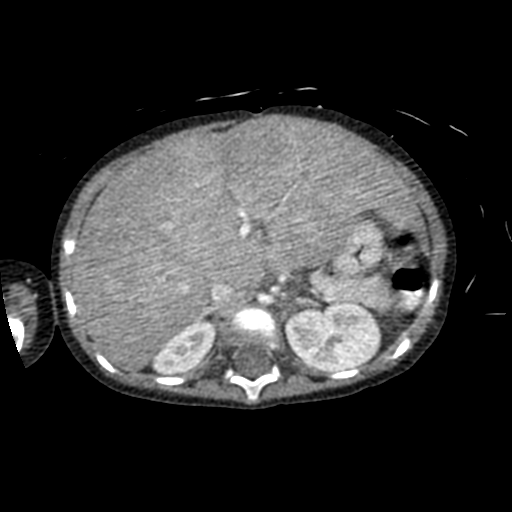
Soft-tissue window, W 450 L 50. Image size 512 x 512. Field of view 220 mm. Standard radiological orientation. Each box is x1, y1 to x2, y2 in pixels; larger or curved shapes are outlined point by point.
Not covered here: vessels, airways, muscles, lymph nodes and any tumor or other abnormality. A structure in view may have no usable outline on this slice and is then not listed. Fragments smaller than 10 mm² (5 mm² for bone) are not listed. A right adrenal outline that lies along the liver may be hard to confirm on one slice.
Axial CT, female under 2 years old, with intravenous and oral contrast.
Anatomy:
[{"structure": "liver", "location": ["outline [258, 117, 296, 118, 321, 124, 375, 151, 408, 187, 425, 224, 428, 251, 424, 251, 414, 231, 393, 227, 378, 214, 366, 211, 326, 262, 270, 273, 240, 295, 204, 304, 189, 322, 164, 340, 138, 371, 121, 369, 106, 356, 87, 331, 74, 294, 75, 251, 92, 203, 106, 183, 142, 153, 176, 138, 225, 131]"]},
{"structure": "right kidney", "location": ["x1=152 y1=322 x2=214 y2=374"]},
{"structure": "right adrenal gland", "location": ["x1=195 y1=305 x2=217 y2=321"]},
{"structure": "spinal canal", "location": ["x1=233 y1=343 x2=270 y2=376"]},
{"structure": "left adrenal gland", "location": ["x1=280 y1=296 x2=322 y2=321"]},
{"structure": "left kidney", "location": ["outline [335, 303, 355, 304, 371, 314, 380, 328, 381, 343, 375, 356, 366, 363, 342, 371, 323, 371, 309, 366, 294, 353, 288, 343, 285, 323, 299, 311, 323, 310]"]},
{"structure": "pancreas", "location": ["x1=308 y1=269 x2=392 y2=312"]},
{"structure": "stomach", "location": ["x1=331 y1=218 x2=383 y2=276"]},
{"structure": "large intestine", "location": ["outline [395, 231, 407, 232, 414, 237, 419, 249, 425, 276, 425, 288, 421, 302, 406, 317, 396, 315, 392, 311, 394, 293, 389, 271, 388, 245, 391, 235]"]},
{"structure": "skeleton", "location": ["x1=9 y1=318 x2=23 y2=348", "x1=64 y1=240 x2=74 y2=254", "x1=65 y1=292 x2=76 y2=315", "x1=97 y1=355 x2=114 y2=371", "x1=156 y1=377 x2=183 y2=385", "outline [274, 367, 277, 369, 279, 374, 277, 378, 274, 381, 264, 384, 259, 389, 254, 399, 251, 399, 248, 396, 247, 391, 241, 385, 232, 382, 230, 378, 226, 376, 227, 373, 231, 371, 233, 376, 241, 376, 253, 382, 263, 375, 270, 374]", "x1=234 y1=309 x2=274 y2=335", "x1=332 y1=369 x2=357 y2=378", "x1=392 y1=339 x2=409 y2=357", "x1=428 y1=281 x2=437 y2=302"]},
{"structure": "outer skin contour", "location": ["outline [293, 103, 342, 112, 388, 135, 419, 165, 446, 206, 456, 244, 453, 290, 439, 332, 410, 367, 380, 384, 342, 397, 238, 409, 179, 405, 133, 397, 100, 382, 59, 345, 33, 357, 19, 349, 1, 305, 4, 300, 1, 262, 39, 263, 47, 257, 66, 200, 82, 176, 103, 154, 123, 140, 172, 119, 218, 110, 256, 109]"]}]